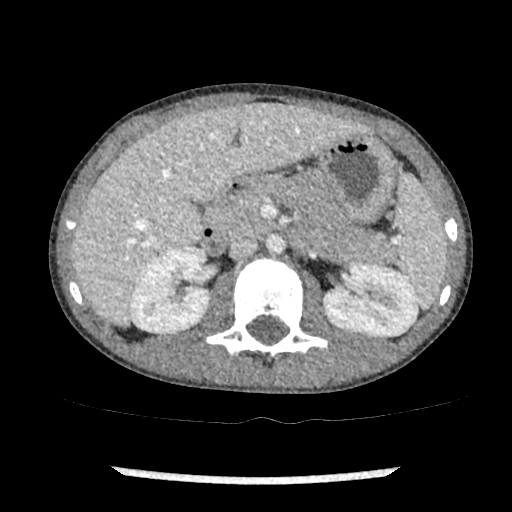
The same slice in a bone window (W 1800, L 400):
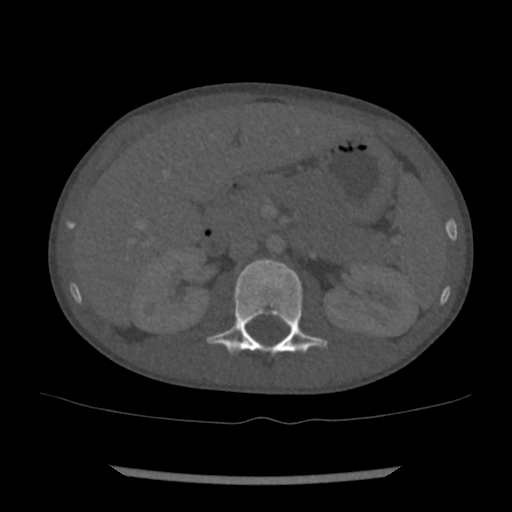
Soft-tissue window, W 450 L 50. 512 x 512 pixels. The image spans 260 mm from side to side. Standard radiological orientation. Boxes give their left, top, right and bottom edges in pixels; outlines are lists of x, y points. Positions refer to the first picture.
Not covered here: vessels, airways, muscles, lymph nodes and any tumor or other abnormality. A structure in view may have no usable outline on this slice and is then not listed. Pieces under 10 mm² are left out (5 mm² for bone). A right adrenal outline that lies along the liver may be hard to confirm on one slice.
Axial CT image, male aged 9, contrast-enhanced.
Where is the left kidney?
Outline (352, 260) (389, 266) (408, 280) (415, 293) (418, 312) (407, 330) (391, 337) (374, 337) (339, 328) (327, 319) (323, 310) (323, 297) (329, 289) (340, 287) (356, 295) (365, 293) (348, 271).
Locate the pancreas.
Outline (264, 174) (273, 175) (275, 177) (275, 184) (271, 194) (261, 199) (259, 213) (262, 217) (273, 221) (274, 228) (270, 232) (260, 235) (230, 237) (217, 221) (216, 216) (219, 209) (230, 199) (249, 191) (252, 188) (253, 179); left=317, top=229, right=397, bottom=263.
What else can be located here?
- Spinal canal: left=247, top=314, right=286, bottom=344
- Liver: outline (250, 102) (304, 107) (366, 126) (376, 133) (339, 136) (302, 159) (236, 175) (225, 181) (210, 199) (195, 201) (193, 203) (200, 216) (197, 240) (162, 250) (140, 269) (128, 295) (128, 325) (119, 326) (104, 320) (86, 299) (72, 260) (78, 222) (98, 179) (123, 151) (164, 123) (196, 112)
- Spleen: outline (405, 171) (415, 177) (435, 208) (445, 240) (441, 285) (437, 297) (427, 309) (422, 308) (412, 281) (402, 271) (398, 262) (398, 249) (403, 233) (395, 220) (395, 204) (398, 179)
- Stomach: outline (357, 134) (370, 135) (381, 140) (391, 152) (395, 166) (395, 182) (389, 201) (379, 217) (368, 223) (355, 223) (348, 217) (320, 162) (320, 155) (328, 144)
- Duodenum: outline (242, 176) (247, 177) (251, 185) (246, 191) (230, 197) (217, 209) (215, 213) (215, 221) (225, 233) (226, 246) (223, 252) (217, 255) (211, 255) (201, 242) (201, 224) (204, 213) (222, 186) (233, 178)
- Small intestine: outline (310, 167) (316, 167) (321, 171) (343, 213) (356, 227) (337, 244) (313, 251) (297, 252) (291, 247) (286, 231) (303, 217) (303, 213) (296, 207) (283, 205) (274, 194) (276, 184) (281, 177)
- Right kidney: outline (180, 246) (196, 246) (206, 252) (206, 260) (193, 279) (198, 286) (209, 291) (203, 315) (196, 324) (182, 331) (165, 334) (145, 331) (135, 325) (130, 315) (129, 303) (134, 284) (152, 260)
- Bones: left=66, top=221, right=75, bottom=229; left=70, top=282, right=81, bottom=303; outline (264, 258) (282, 262) (297, 274) (302, 289) (299, 328) (305, 334) (326, 340) (325, 347) (311, 346) (305, 352) (284, 351) (273, 355) (269, 351) (249, 349) (232, 354) (223, 344) (206, 341) (208, 336) (224, 332) (234, 324) (234, 289) (239, 273) (249, 263) with a hole (261, 313) (277, 315) (290, 328) (284, 338) (271, 346) (261, 344) (245, 329) (245, 325); left=440, top=286, right=450, bottom=304; left=445, top=218, right=457, bottom=240
- Skin surface: outline (232, 83) (313, 88) (379, 106) (418, 132) (455, 181) (471, 227) (472, 262) (467, 291) (445, 330) (416, 357) (392, 373) (357, 387) (324, 393) (252, 393) (178, 385) (142, 375) (110, 359) (89, 343) (65, 315) (50, 275) (49, 240) (56, 206) (78, 163) (114, 123) (131, 111) (185, 90)